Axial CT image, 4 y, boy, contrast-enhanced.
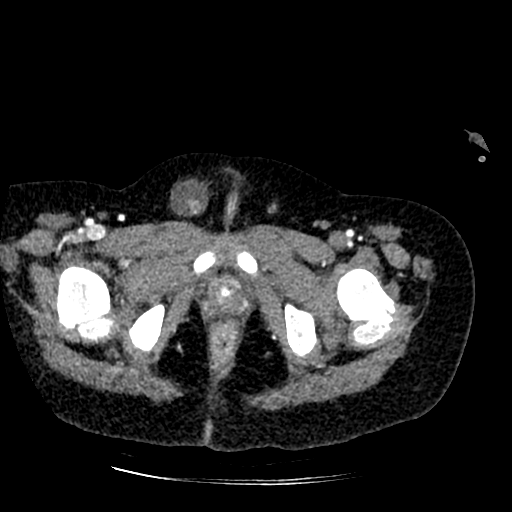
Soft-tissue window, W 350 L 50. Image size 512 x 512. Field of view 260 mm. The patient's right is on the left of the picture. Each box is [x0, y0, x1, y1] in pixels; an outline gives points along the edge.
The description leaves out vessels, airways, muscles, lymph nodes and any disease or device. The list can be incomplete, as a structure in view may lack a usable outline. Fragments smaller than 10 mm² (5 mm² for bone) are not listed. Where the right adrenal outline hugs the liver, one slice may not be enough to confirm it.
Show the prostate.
At [206, 273, 248, 315].
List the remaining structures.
Right proximal femur: outline 73,266 93,272 107,287 109,309 101,316 109,320 112,326 111,330 102,337 96,339 83,337 76,328 64,326 59,320 58,290 60,277 65,270
Rectum: [210, 319, 239, 370]
Left proximal femur: outline 357,269 369,272 394,304 393,319 389,328 380,338 368,344 361,344 353,337 354,329 367,321 349,318 342,309 336,295 340,278 345,273
Other bones: [129, 305, 164, 350]; [194, 252, 214, 272]; [237, 252, 257, 273]; [284, 304, 316, 355]
Skin surface: outline 199,152 277,160 346,192 417,202 435,210 451,223 461,236 471,260 474,307 457,369 443,395 429,410 411,420 337,445 306,451 256,449 226,453 196,447 142,444 96,435 67,423 52,409 22,358 1,300 1,211 9,194 20,184 45,180 80,180 122,186 165,160